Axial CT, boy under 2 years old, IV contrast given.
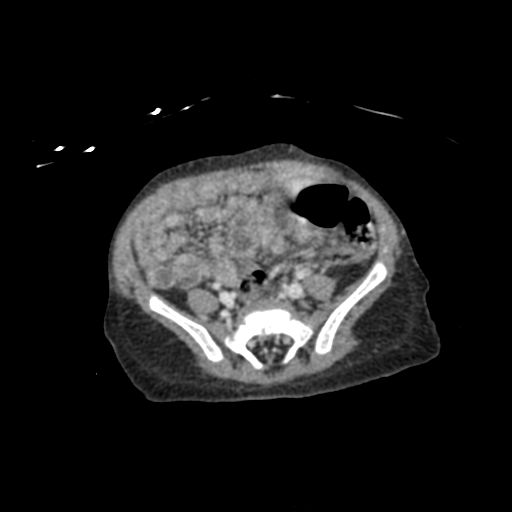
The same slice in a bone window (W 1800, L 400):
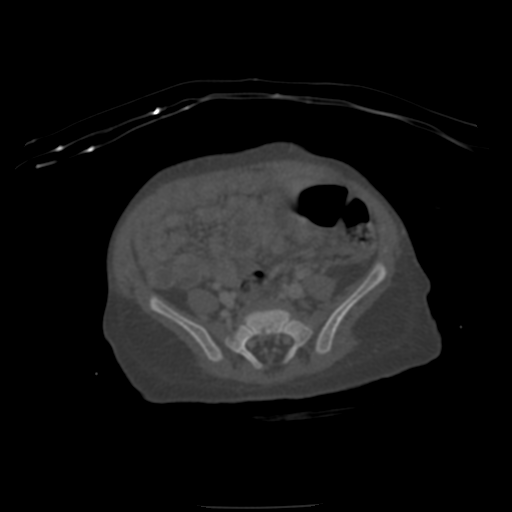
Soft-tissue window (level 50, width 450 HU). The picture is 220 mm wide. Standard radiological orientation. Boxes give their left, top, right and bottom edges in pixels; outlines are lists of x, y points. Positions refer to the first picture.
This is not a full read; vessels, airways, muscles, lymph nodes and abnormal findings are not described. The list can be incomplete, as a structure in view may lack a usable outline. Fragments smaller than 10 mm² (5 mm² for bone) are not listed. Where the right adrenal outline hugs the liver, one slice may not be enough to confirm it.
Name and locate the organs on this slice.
| Structure | Location |
|---|---|
| Large intestine | outline (142, 220) (145, 222) (146, 225) (146, 239) (151, 264) (150, 275) (146, 274) (145, 269) (138, 261) (134, 244) (135, 226); outline (315, 183) (342, 184) (368, 204) (377, 231) (376, 248) (368, 259) (325, 270) (309, 262) (306, 248) (294, 236) (286, 205) (297, 191) |
| Small intestine | outline (264, 169) (316, 172) (327, 178) (303, 185) (285, 204) (291, 235) (283, 238) (284, 249) (273, 254) (259, 246) (255, 251) (255, 263) (274, 282) (278, 293) (241, 302) (233, 287) (209, 277) (190, 287) (150, 287) (147, 278) (152, 275) (152, 257) (148, 224) (144, 218) (137, 220) (138, 217) (157, 199) (189, 184) (220, 175) with a hole (192, 206) (196, 208) (201, 222) (218, 221) (209, 238) (213, 252) (209, 256) (176, 255) (173, 252) (188, 240) (188, 234) (179, 232) (178, 228) (182, 211) |
| Bones | outline (152, 296) (155, 296) (180, 315) (202, 326) (218, 347) (221, 352) (222, 358) (218, 361) (213, 361) (209, 359) (201, 346) (188, 331) (175, 321) (151, 309) (149, 301); outline (272, 309) (285, 310) (289, 313) (291, 319) (308, 326) (312, 332) (286, 362) (284, 360) (295, 342) (291, 336) (282, 332) (268, 334) (263, 332) (253, 335) (246, 342) (245, 347) (261, 364) (260, 368) (256, 368) (242, 354) (232, 350) (226, 344) (225, 339) (229, 338) (232, 340) (234, 338) (234, 334) (239, 326) (245, 322) (244, 318) (248, 314) (255, 311); outline (377, 263) (381, 263) (386, 270) (384, 278) (364, 294) (347, 311) (334, 333) (330, 349) (325, 353) (318, 353) (316, 351) (316, 342) (328, 318) (335, 309) (357, 289) |
| Skin surface | outline (278, 143) (297, 146) (350, 168) (394, 211) (425, 277) (429, 308) (438, 335) (435, 352) (426, 361) (392, 375) (301, 398) (201, 402) (159, 401) (147, 397) (122, 369) (105, 331) (108, 251) (120, 217) (140, 189) (167, 168) (197, 158) |